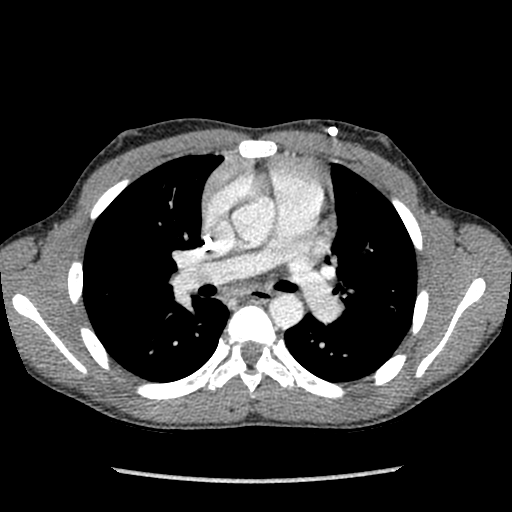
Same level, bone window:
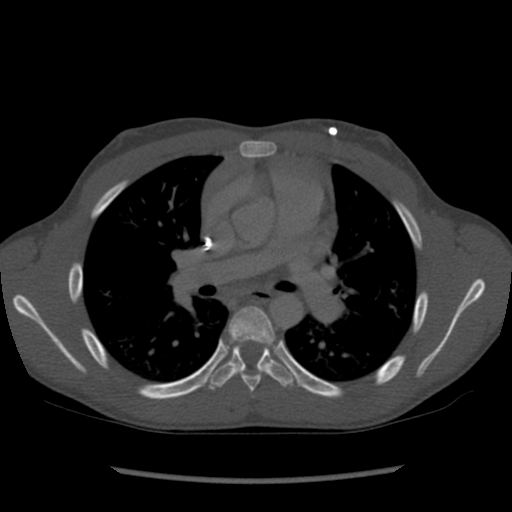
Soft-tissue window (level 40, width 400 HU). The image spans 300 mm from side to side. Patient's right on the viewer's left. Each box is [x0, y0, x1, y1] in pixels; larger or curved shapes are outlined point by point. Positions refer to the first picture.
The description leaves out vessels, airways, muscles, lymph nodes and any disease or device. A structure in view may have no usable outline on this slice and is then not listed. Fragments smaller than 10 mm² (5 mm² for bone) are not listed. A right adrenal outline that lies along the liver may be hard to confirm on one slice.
Pediatric CT, axial slice, 12 y, boy, IV and oral contrast given.
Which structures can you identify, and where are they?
Right lung: outline 186,156 219,156 221,160 209,172 201,189 200,243 186,248 176,247 169,253 175,269 169,274 167,284 171,287 173,301 192,317 196,317 193,304 196,296 220,302 227,310 227,318 215,348 202,364 177,379 158,381 125,367 108,351 96,333 84,301 84,257 96,221 115,199 144,175 with a hole 175,185 174,207 169,211 167,201 with a hole 185,228 190,236 186,242 181,237; [200, 286, 214, 295]
Heart: outline 267,167 290,167 305,172 322,182 333,199 335,227 315,271 329,287 329,293 318,309 312,310 307,306 301,285 284,263 272,271 223,285 214,284 204,266 203,214 208,199 232,178
Vertebral canal: [240, 343, 261, 362]
Esophagus: [245, 288, 272, 302]
Left lung: outline 335,164 363,179 393,207 409,237 415,258 415,298 407,330 378,367 343,381 332,381 313,373 286,344 286,332 306,316 328,327 347,314 345,300 356,292 339,277 337,270 342,263 332,250 339,227 332,181 with a hole 368,241 374,250 361,256 359,252
Bone: outline 17,294 20,294 29,300 48,328 83,366 84,371 78,369 64,355 47,333 35,321 19,313 16,310 12,300; [68, 264, 81, 301]; outline 85,329 89,330 103,347 107,361 107,365 105,367 100,365 94,359 84,343 82,338 82,331; outline 123,181 126,183 125,186 97,215 92,216 92,209 98,200 110,188; outline 247,306 255,306 263,311 273,330 274,344 281,341 304,369 337,386 340,393 335,397 325,397 296,383 284,386 264,372 252,390 239,374 235,374 213,389 205,384 184,395 167,399 152,399 140,392 148,384 174,382 191,375 208,361 220,341 230,348 238,346 245,364 244,372 251,376 257,374 256,365 266,346 252,340 233,340 228,332 234,315; [240, 140, 275, 157]; outline 395,356 402,356 404,358 401,368 388,381 381,384 377,383 376,374 378,370 387,361; outline 396,201 402,204 415,219 421,233 421,245 419,247 412,240 408,230 396,209 394,205; [414, 292, 427, 331]; outline 478,278 480,278 485,284 485,288 482,294 477,300 471,303 461,313 442,348 424,371 420,375 417,375 416,373 420,363 440,343 466,292 471,284
Body surface (skin): outline 180,118 204,118 244,126 329,119 368,128 386,136 440,198 483,218 510,238 510,300 494,340 463,374 417,406 385,423 360,430 237,427 155,431 116,421 44,385 26,367 1,299 1,240 53,212 92,159 115,137 133,128